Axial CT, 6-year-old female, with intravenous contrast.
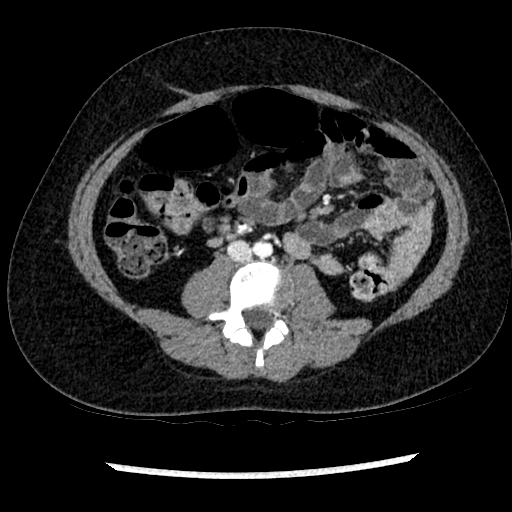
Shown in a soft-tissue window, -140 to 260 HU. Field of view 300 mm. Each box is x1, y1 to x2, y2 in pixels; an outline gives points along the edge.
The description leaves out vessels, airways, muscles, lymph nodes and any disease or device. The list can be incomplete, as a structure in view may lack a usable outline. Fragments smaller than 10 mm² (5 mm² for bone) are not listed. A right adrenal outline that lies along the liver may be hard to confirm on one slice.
Outlined structures:
- Small intestine: outline [324, 106, 347, 110, 381, 126, 408, 145, 427, 167, 437, 188, 432, 237, 410, 273, 395, 273, 382, 243, 362, 231, 349, 234, 329, 248, 343, 266, 344, 270, 339, 275, 325, 274, 309, 261, 289, 255, 283, 248, 283, 233, 288, 228, 327, 221, 352, 206, 364, 194, 386, 189, 372, 157, 361, 158, 362, 178, 358, 182, 339, 188, 328, 187, 291, 222, 265, 225, 252, 221, 236, 209, 222, 206, 223, 198, 236, 189, 240, 168, 247, 159, 301, 145, 318, 127]
- Large intestine: outline [149, 171, 192, 182, 227, 182, 231, 188, 221, 196, 218, 206, 203, 215, 188, 234, 168, 232, 168, 258, 146, 279, 131, 280, 118, 271, 114, 255, 104, 244, 103, 227, 118, 180]; outline [263, 85, 287, 88, 316, 102, 317, 123, 305, 139, 286, 148, 273, 149, 241, 138, 239, 153, 230, 163, 194, 171, 163, 171, 147, 165, 140, 158, 137, 140, 150, 125, 208, 102, 226, 104, 236, 94]; outline [367, 250, 372, 250, 378, 253, 390, 270, 396, 276, 403, 278, 403, 282, 394, 291, 374, 301, 358, 299, 349, 289, 349, 282, 356, 269, 357, 259]
- Skeleton: outline [262, 261, 276, 270, 275, 281, 277, 283, 272, 301, 270, 303, 255, 304, 241, 310, 244, 327, 251, 336, 251, 344, 247, 346, 232, 342, 223, 333, 225, 321, 223, 319, 210, 319, 209, 316, 215, 312, 224, 312, 229, 309, 231, 305, 230, 284, 236, 272, 249, 263]; x1=255 y1=349 x2=263 y2=366; outline [278, 320, 281, 320, 285, 324, 287, 328, 287, 333, 284, 335, 283, 339, 279, 343, 273, 344, 268, 348, 264, 349, 263, 343, 265, 335]
- Outer skin contour: outline [247, 26, 312, 30, 358, 42, 404, 65, 447, 105, 479, 149, 510, 215, 510, 298, 499, 329, 485, 351, 451, 380, 402, 403, 369, 411, 313, 415, 243, 410, 139, 417, 101, 411, 78, 403, 54, 389, 33, 369, 21, 352, 10, 324, 6, 296, 8, 269, 26, 208, 74, 118, 114, 72, 167, 42, 201, 32]